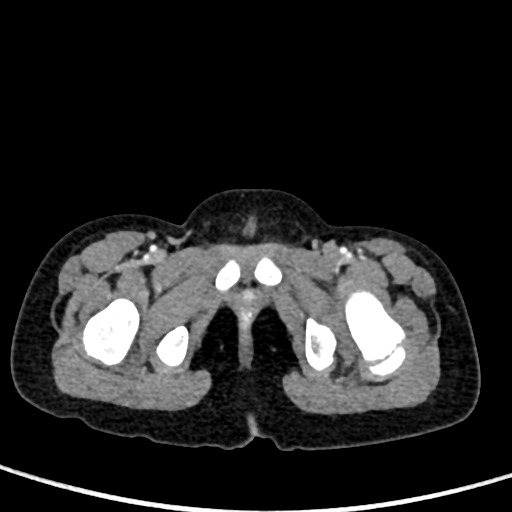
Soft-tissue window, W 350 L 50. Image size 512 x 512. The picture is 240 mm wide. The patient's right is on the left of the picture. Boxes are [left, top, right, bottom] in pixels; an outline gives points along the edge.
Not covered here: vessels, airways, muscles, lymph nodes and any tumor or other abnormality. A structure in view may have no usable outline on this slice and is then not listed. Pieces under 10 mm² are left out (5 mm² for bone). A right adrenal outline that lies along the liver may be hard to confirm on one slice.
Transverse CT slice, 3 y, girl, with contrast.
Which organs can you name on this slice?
Rectum, upper right femur and upper left femur.
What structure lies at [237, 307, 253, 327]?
Rectum.
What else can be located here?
Upper right femur: outline 118,297 127,298 134,303 139,313 139,326 123,359 115,365 107,365 91,357 86,352 82,338 86,322
Upper left femur: outline 359,289 368,290 374,294 389,316 402,328 404,334 399,343 405,352 403,360 394,371 386,375 377,375 369,370 370,366 379,364 381,360 367,360 363,356 346,322 346,301 351,292
Remaining bones: [156, 326, 188, 366]; [216, 260, 239, 289]; [254, 258, 281, 284]; [305, 318, 335, 370]
Body surface (skin): outline 238,188 286,192 308,204 330,224 386,228 428,246 453,275 473,329 481,378 477,400 469,414 458,423 433,433 345,453 288,451 262,442 237,449 178,449 142,439 105,435 76,421 45,413 19,393 10,367 10,348 20,306 38,265 65,234 81,224 114,214 143,214 181,224 207,198